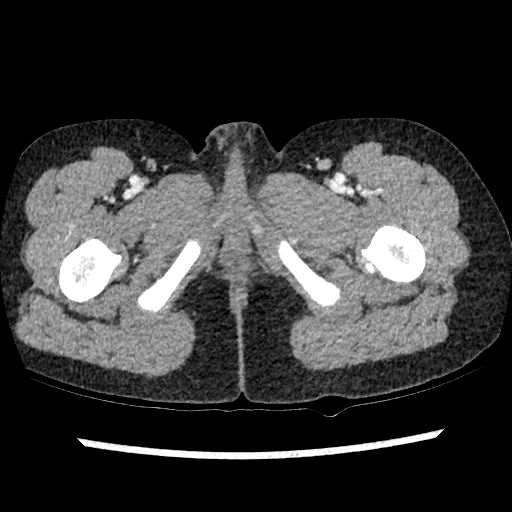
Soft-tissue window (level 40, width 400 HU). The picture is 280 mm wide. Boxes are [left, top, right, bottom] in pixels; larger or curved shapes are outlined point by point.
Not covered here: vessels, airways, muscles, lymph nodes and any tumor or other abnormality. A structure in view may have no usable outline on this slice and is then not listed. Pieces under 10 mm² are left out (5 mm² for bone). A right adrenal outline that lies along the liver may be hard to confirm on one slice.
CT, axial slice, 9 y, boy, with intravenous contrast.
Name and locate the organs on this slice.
Right proximal femur: outline 93,238 99,240 112,253 121,258 100,292 86,300 76,301 65,295 60,287 60,267 68,254
Left proximal femur: outline 386,225 413,235 423,248 425,255 424,268 417,277 410,281 389,279 377,267 370,272 365,266 370,260 361,254 362,250 370,245 375,232
Other bones: outline 189,241 196,242 200,248 196,259 165,303 159,309 156,311 144,309 138,303 139,297 166,273; outline 282,241 285,241 298,257 316,275 333,284 339,290 339,297 332,304 322,305 318,303 304,289 280,257 278,251
Skin surface: outline 124,118 162,124 193,143 201,142 214,129 231,122 254,124 276,143 286,142 315,124 344,118 397,118 436,131 468,160 510,227 510,298 497,335 481,354 454,373 411,389 366,399 326,398 294,405 246,401 216,405 167,404 95,393 39,375 24,361 1,299 1,213 20,158 36,139 70,124